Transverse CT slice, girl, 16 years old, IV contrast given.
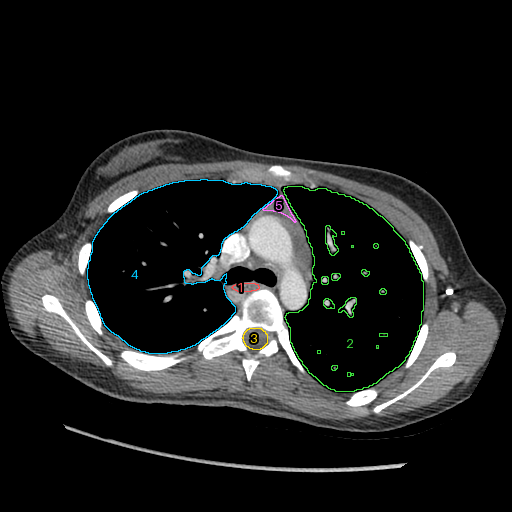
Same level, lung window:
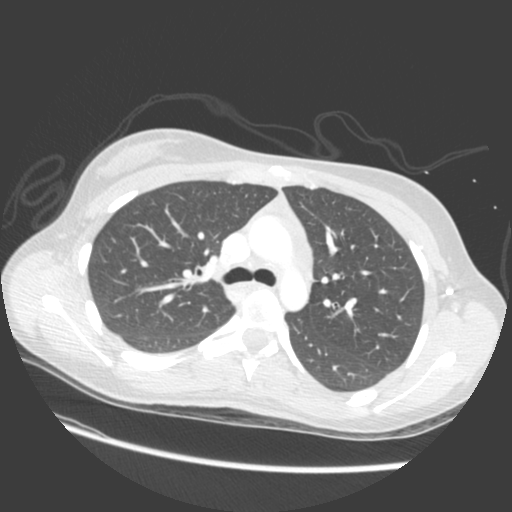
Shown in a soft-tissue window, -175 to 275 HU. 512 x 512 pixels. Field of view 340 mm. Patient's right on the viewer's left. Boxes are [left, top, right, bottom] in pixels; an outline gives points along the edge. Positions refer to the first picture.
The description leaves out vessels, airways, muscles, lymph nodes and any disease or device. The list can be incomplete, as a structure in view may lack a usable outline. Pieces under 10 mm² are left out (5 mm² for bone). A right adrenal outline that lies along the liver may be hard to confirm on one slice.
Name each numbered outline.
1: esophagus
2: left lung
3: spinal canal
4: right lung
5: thymus
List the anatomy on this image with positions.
Spinal canal: [242, 328, 267, 349]
Right lung: outline 200,179 261,184 275,188 277,194 243,227 223,240 219,254 209,259 201,268 200,275 188,269 183,272 184,281 192,284 211,278 219,280 226,273 223,288 235,306 231,317 185,349 167,353 140,351 111,332 100,317 87,279 92,241 107,219 139,194 172,182
Left lung: outline 287,186 302,186 310,190 326,188 366,204 405,241 421,273 423,310 411,350 398,367 368,387 354,391 328,388 308,372 290,342 290,328 284,317 288,312 301,310 308,303 310,289 316,280 312,274 312,248 304,226 284,194 283,189 with a hole 327,225 336,234 332,237 338,250 333,255 325,242 with a hole 351,297 356,299 356,303 350,317 344,310 338,310 with a hole 326,298 332,302 333,308 323,304
Thymus: outline 280,195 283,196 296,221 295,222 280,212 262,209
Esophagus: [231, 283, 259, 291]
Right breast: outline 155,130 197,134 233,147 238,156 233,160 159,163 121,177 93,197 85,198 78,193 77,187 83,174 102,152 125,138
Bones: outline 45,295 52,295 58,300 67,316 82,335 97,350 111,361 110,365 108,365 83,342 71,325 61,315 55,312 48,311 44,307 42,297; [78, 244, 91, 273]; outline 88,301 92,302 97,310 100,319 101,333 97,332 92,327 88,319 85,309 86,302; outline 132,191 136,192 136,194 132,198 113,211 108,210 112,202 120,196; [121, 351, 179, 370]; outline 262,289 268,290 277,300 282,313 282,324 287,331 289,345 302,370 290,359 280,343 278,333 275,330 270,331 261,326 247,327 244,330 242,342 246,348 242,351 233,349 207,359 204,357 203,351 198,349 201,342 222,328 234,316 241,319 245,300 254,292 with a hole 258,299 264,304 262,308 267,312 267,316 272,323 270,325 256,323 249,319 247,307 252,301 with a hole 230,331 234,333 219,340 211,340 216,335; [242, 359, 258, 379]; [260, 340, 277, 356]; [270, 166, 289, 175]; [347, 390, 376, 406]; outline 447,352 453,352 456,356 455,361 450,366 438,367 432,370 417,387 403,397 386,406 378,412 374,411 374,408 376,406 395,398 415,385 428,371 434,362 441,355; outline 425,324 428,328 428,333 424,344 418,356 412,364 407,367 406,364 414,348 420,330; outline 411,241 418,247 421,246 420,251 425,258 428,268 427,278 424,278 422,271 412,252 410,247
Skin surface: outline 153,130 192,132 243,150 272,156 374,168 401,176 428,192 451,219 475,268 503,302 503,318 495,344 468,396 450,409 407,427 383,433 347,433 234,407 121,401 83,385 22,344 12,330 1,296 2,271 24,244 58,219 80,178 102,152 124,138